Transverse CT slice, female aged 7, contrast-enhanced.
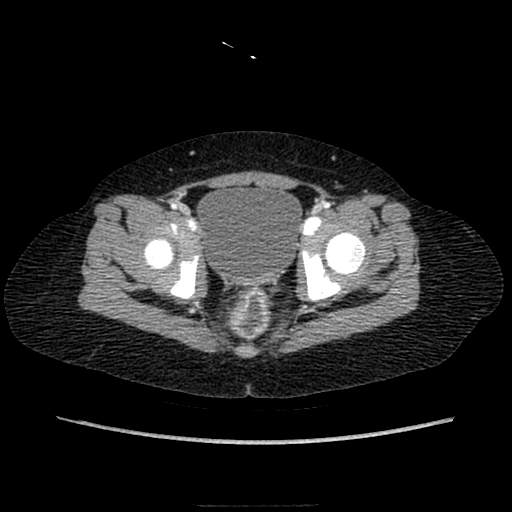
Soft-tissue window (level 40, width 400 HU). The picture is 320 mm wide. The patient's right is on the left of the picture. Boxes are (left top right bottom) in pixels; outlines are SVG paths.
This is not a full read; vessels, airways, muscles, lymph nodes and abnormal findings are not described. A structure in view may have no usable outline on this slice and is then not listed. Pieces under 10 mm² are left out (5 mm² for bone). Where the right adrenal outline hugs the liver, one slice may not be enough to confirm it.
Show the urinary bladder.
Outline M242 187L282 190L295 197L301 206L295 254L280 274L265 282L243 283L224 279L214 271L206 256L197 211L200 200L216 190Z.
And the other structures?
Right femoral head: (145 240 171 267)
Rectum: (229 288 269 340)
Left femoral head: (326 233 364 274)
Other bones: outline M195 256H197V265L195 272V284L193 287L194 292L186 298L174 295L170 290L173 286L177 284L180 279V264L183 262L191 263L195 259Z; outline M302 252H305L310 258H312L316 254L318 255L321 259L324 274L329 278L331 282H335L340 287L336 293L319 299H312L308 295V286Z; (303 217 320 234)
Skin surface: outline M239 130L296 134L357 154L384 170L416 199L465 221L488 245L501 270L503 289L496 307L449 357L433 367L358 387L288 399L200 397L159 389L56 361L29 349L16 337L4 304L3 288L20 255L46 225L78 208L105 177L142 156L198 136Z